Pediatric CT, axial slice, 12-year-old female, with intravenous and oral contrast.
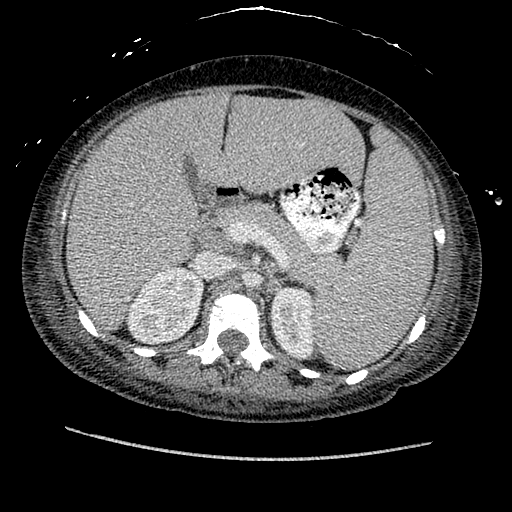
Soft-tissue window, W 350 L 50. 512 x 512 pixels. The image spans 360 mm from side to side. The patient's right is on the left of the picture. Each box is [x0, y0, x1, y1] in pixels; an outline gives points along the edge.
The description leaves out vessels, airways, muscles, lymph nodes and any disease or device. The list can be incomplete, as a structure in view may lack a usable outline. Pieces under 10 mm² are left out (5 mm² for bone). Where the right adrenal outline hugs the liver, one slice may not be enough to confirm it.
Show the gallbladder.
Outline 187,157 190,157 195,163 205,193 205,201 203,203 197,202 192,193 184,166 184,160.
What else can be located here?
Liver: outline 202,94 310,98 337,109 351,120 363,139 362,184 359,186 340,167 325,165 272,192 253,192 232,182 219,182 209,189 196,159 186,154 182,158 182,167 187,188 197,205 194,248 181,264 164,267 149,277 131,300 123,324 116,330 105,329 90,317 76,298 66,268 66,227 80,174 98,144 134,114 160,102
Right kidney: outline 168,268 188,269 201,278 203,290 199,309 184,335 158,344 141,342 135,339 128,329 130,308 139,291 154,276
Duodenum: outline 211,200 215,201 218,206 208,219 209,235 199,239 197,236 199,220 204,209
Pancreas: outline 243,204 266,208 283,218 312,255 339,256 343,260 343,266 337,278 325,287 317,288 299,272 278,240 262,227 245,220 238,220 226,227 218,227 214,223 213,216 218,211
Stomach: [214, 185, 242, 205]; outline 329,166 338,168 350,179 361,202 341,247 333,253 316,254 306,246 293,226 278,211 276,197 286,186 309,178
Spinal canal: [217, 329, 248, 355]
Left kidney: outline 286,287 302,288 308,291 312,297 311,324 314,351 313,355 308,358 300,359 284,351 276,341 272,330 270,318 272,303 277,293
Spleen: outline 374,126 393,132 409,149 421,170 432,229 433,269 425,299 398,342 371,363 355,369 343,369 330,364 318,350 314,328 315,300 320,292 339,279 361,225 365,208 364,180 375,146 369,133
Skeleton: outline 80,311 82,311 92,323 97,335 92,334 84,327 79,317; [134, 348, 155, 356]; outline 228,294 244,296 256,306 259,340 262,347 272,356 263,360 257,370 241,355 241,352 249,344 247,336 234,327 229,327 218,334 216,341 222,353 211,363 203,363 198,355 187,352 204,343 208,336 211,309 216,305 215,302 221,295; [300, 369, 319, 377]; [346, 370, 367, 384]; outline 422,316 425,320 424,327 421,333 413,341 410,341 409,336 411,331 416,322; [434, 229, 443, 243]
Outer skin contour: outline 245,54 271,54 313,62 362,82 391,99 438,148 456,174 471,206 481,248 481,286 469,332 458,351 441,369 404,387 373,409 301,423 237,423 154,409 106,391 69,370 46,346 28,312 22,287 26,227 42,178 68,137 96,111 150,80 206,60